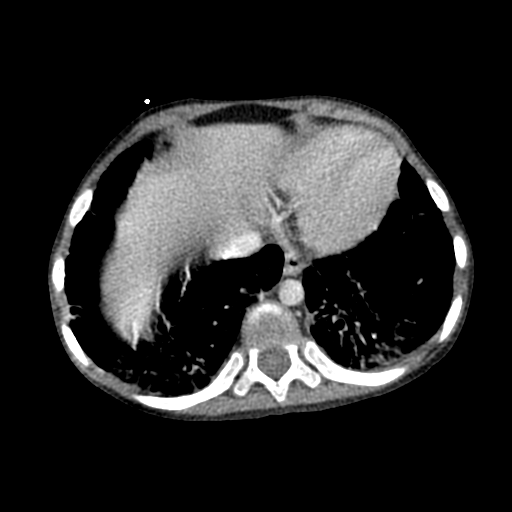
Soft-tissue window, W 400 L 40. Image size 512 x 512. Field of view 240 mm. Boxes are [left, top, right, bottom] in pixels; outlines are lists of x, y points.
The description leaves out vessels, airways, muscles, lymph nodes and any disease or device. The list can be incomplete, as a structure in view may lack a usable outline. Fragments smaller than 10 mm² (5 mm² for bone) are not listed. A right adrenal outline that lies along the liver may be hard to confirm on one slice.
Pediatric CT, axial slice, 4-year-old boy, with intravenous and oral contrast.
Anatomy:
[{"structure": "right lung", "location": ["outline 141,142 149,144 149,152 141,157 133,176 123,185 125,191 119,200 110,206 111,228 106,241 91,253 95,259 94,296 86,304 71,303 66,292 66,261 71,253 74,231 87,214 97,215 92,203 102,175 119,156", "outline 267,246 275,246 281,251 283,262 279,277 266,283 253,268 250,271 252,278 241,284 236,292 228,294 232,301 224,302 221,309 224,312 236,309 239,327 209,381 200,388 166,395 125,381 99,365 74,333 72,323 86,320 100,326 108,346 113,336 134,350 142,341 154,345 162,340 174,340 170,331 178,325 173,320 176,308 190,299 188,287 195,278 211,266 251,258 with a hole 210,309 216,318 223,319 211,332 207,317 203,315 with a hole 185,318 193,319 195,329 192,332 181,324"], "area": "about 33.9 cm² on this slice"},
{"structure": "liver", "location": ["outline 210,126 273,126 278,131 281,145 265,159 262,169 264,217 243,229 190,243 174,253 159,275 145,325 138,332 127,335 118,328 102,290 118,244 118,220 134,183 144,169 172,153 186,131"], "area": "about 40.1 cm² on this slice"},
{"structure": "spinal canal", "location": ["[258, 348, 289, 378]"]},
{"structure": "heart", "location": ["outline 334,122 373,128 393,143 400,158 396,180 399,197 389,201 377,227 358,243 337,253 316,256 302,246 290,201 272,183 268,166 273,158 308,141 325,125"], "area": "about 26.9 cm² on this slice"},
{"structure": "esophagus", "location": ["[286, 251, 303, 273]"]},
{"structure": "left lung", "location": ["outline 404,163 414,170 426,188 453,248 451,296 441,322 428,337 414,331 417,324 414,319 389,317 373,309 367,298 371,286 364,285 348,267 344,275 353,287 347,292 350,303 329,301 325,297 313,308 306,303 304,276 307,270 314,269 319,260 329,263 336,257 346,259 349,252 378,231 391,205 401,199 398,182"], "area": "about 27.0 cm² on this slice"},
{"structure": "skeleton", "location": ["[52, 258, 64, 290]", "[62, 325, 87, 364]", "[70, 190, 91, 225]", "outline 235,353 238,353 241,356 242,364 233,376 229,386 213,397 182,409 165,409 154,407 140,401 136,397 153,396 160,398 175,398 197,393 213,382 231,359 232,355", "outline 290,344 297,347 297,357 303,364 319,376 319,382 315,386 312,387 302,379 295,377 288,383 284,398 280,401 266,385 260,381 255,381 242,396 234,393 234,385 248,367 251,349 255,348 257,350 256,363 258,369 277,383 291,365 289,352 286,348 286,346", "[254, 304, 279, 316]", "outline 307,342 314,343 330,361 347,370 363,373 377,373 396,368 403,368 403,371 392,380 379,385 360,385 337,381 326,377 312,362 307,359 304,353", "[428, 180, 448, 210]", "[440, 297, 461, 339]", "[454, 236, 466, 267]"]},
{"structure": "outer skin contour", "location": ["outline 300,95 344,98 383,113 403,130 445,189 465,231 472,257 469,302 454,342 433,366 403,386 375,397 318,411 229,421 188,421 153,415 109,395 94,384 70,356 52,306 52,253 68,207 82,181 119,133 152,107 192,98 249,100"]}]